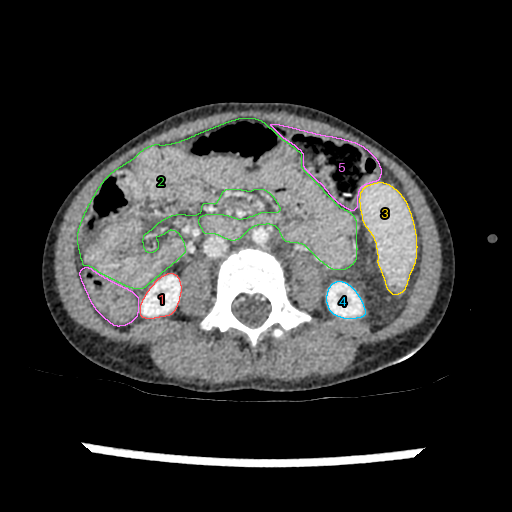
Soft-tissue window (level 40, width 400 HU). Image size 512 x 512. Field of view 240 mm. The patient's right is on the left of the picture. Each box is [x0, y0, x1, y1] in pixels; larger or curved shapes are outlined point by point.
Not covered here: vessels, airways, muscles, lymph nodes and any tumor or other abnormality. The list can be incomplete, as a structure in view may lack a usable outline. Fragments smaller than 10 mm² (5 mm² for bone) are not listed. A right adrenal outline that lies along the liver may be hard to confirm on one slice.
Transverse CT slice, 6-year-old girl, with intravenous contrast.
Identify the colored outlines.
1: right kidney
2: small intestine
3: spleen
4: left kidney
5: large intestine
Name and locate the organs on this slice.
Spleen: outline 377,182 389,184 401,194 411,213 416,234 415,263 405,289 398,294 392,294 386,287 377,262 376,243 362,220 360,210 360,192 365,186; about 9.4 cm² on this slice
Small intestine: outline 238,118 261,120 299,151 303,169 337,205 354,216 357,249 353,264 345,269 332,269 303,244 285,241 279,230 268,223 253,226 235,240 202,231 198,219 205,214 241,219 260,212 277,212 280,209 278,204 263,189 226,189 216,203 204,203 196,215 177,214 159,222 143,236 145,250 154,251 158,247 156,236 171,229 181,236 185,252 143,288 126,286 82,264 77,244 78,228 96,190 111,172 148,146 178,142; about 55.8 cm² on this slice
Large intestine: outline 84,267 91,268 105,278 132,291 138,297 137,316 131,322 119,326 113,325 95,309 79,275 80,270; outline 270,124 355,142 376,158 381,168 380,177 360,188 357,207 350,210 338,203 304,168 301,151 283,138; about 14.1 cm² on this slice
Right kidney: [140, 273, 181, 318]; about 3.1 cm² on this slice
Left kidney: [326, 281, 365, 318]; about 2.5 cm² on this slice
Skeleton: outline 246,249 259,250 275,259 283,274 287,300 295,309 308,316 306,321 288,329 274,323 262,331 254,342 245,332 235,327 221,330 216,326 203,326 204,319 216,302 218,276 222,264 233,254 with a hole 240,292 259,292 270,301 270,314 260,327 249,328 233,315 231,302
Outer skin contour: outline 218,103 287,103 324,112 392,153 425,184 449,229 454,276 443,317 434,333 416,352 382,369 322,389 293,393 208,393 145,383 119,375 88,359 65,337 49,309 42,276 46,239 61,205 91,171 132,138 178,113